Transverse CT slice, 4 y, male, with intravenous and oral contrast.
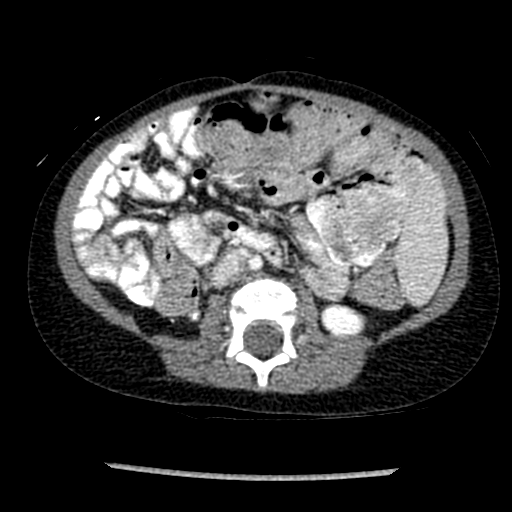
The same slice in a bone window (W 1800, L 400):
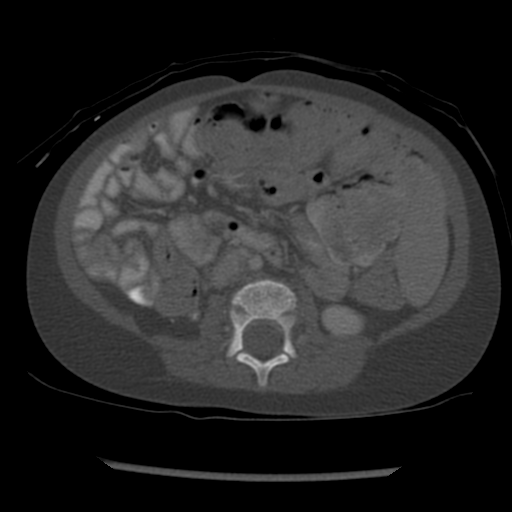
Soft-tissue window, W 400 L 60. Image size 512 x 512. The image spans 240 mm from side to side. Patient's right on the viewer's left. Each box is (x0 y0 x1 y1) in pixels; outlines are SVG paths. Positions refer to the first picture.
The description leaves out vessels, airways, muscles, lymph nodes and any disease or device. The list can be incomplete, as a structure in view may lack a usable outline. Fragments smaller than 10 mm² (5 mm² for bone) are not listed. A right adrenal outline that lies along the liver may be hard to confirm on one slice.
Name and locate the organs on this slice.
The small intestine is at outline M197 103L203 105V111L194 141L209 153L211 166L208 176L192 185L188 175L183 194L172 201H155L128 192H122L115 198L121 218H143L161 224L146 246L162 279L153 304L143 305L132 300L118 284L94 280L83 271L72 243L70 222L86 179L115 145L150 120Z; outline M211 210L263 230L275 237L281 250L282 266L276 264L254 246L244 242L238 235L223 237L213 258L204 265L199 266L188 258L174 244L168 224L186 214L198 215Z; outline M253 165H278L295 171L316 168L326 171L333 183L357 175H375L388 183L365 181L270 206L262 199L250 197L222 184L213 174L229 175Z; outline M298 210L303 213L315 228L329 259L335 264L347 266L350 269L347 284L338 299H329L320 295L300 275L305 259L291 223L292 215Z. The large intestine is at outline M163 227L167 230L173 248L199 274L197 306L172 317L160 313L155 305L156 297L164 284L165 278L156 261L152 246Z; outline M250 87L306 96L345 110L404 140L429 162L432 170L421 169L413 180L399 235L372 262L357 266L333 259L306 207L316 196L365 185L391 186L392 182L386 177L367 172L335 180L327 169L318 165L296 168L277 162L250 163L227 172L214 169L211 151L197 140L206 101Z; outline M394 245L396 248L393 273L403 293L404 303L397 309L384 310L355 298L351 293L353 283Z. Spinal canal: (245 323 280 356). Left kidney: (322 305 364 335). Spleen: outline M422 171L433 173L440 178L443 185L447 248L435 292L428 302L417 306L410 301L402 286L397 266V250L414 184Z. Bones: outline M260 279L281 282L296 298L295 307L283 314L295 317L289 334L296 356L274 366L268 372L264 386L258 383V376L250 366L238 361L234 355L231 357L227 355L234 329L230 317L232 298L246 284Z with a hole M264 318L275 320L282 327L284 344L280 354L261 362L241 350L243 348L242 333L253 320Z. The skin surface is at outline M280 70L317 74L374 91L436 129L467 163L487 208L499 267L497 316L479 359L457 383L430 399L391 413L341 418L259 414L155 403L108 391L78 376L51 352L42 339L28 299L27 263L32 227L40 201L54 175L99 127L162 88L195 78L244 80Z.